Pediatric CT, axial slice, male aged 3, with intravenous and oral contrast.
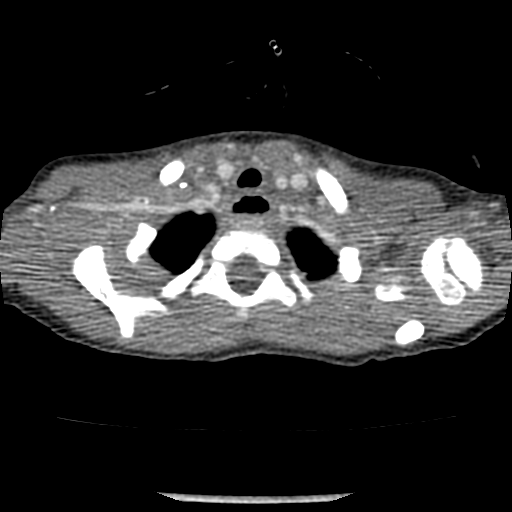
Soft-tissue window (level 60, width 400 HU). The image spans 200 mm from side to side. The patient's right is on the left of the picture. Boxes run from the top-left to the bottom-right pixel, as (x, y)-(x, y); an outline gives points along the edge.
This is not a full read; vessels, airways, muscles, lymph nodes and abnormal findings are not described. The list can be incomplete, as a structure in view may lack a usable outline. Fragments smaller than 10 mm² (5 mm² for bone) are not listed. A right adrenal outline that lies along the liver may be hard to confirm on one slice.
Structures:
Spinal canal: outline (244, 254) (255, 257) (260, 263) (262, 270) (261, 281) (256, 286) (249, 289) (235, 287) (228, 280) (228, 267) (231, 261) (236, 256)
Right lung: outline (187, 213) (197, 216) (210, 216) (213, 220) (213, 232) (197, 252) (193, 261) (182, 271) (177, 272) (158, 261) (153, 256) (151, 248) (158, 234) (167, 225) (178, 216)
Left lung: outline (300, 230) (310, 234) (333, 257) (335, 263) (333, 268) (328, 273) (319, 277) (312, 277) (310, 275) (311, 273) (307, 269) (304, 269) (299, 265) (290, 244) (290, 238) (294, 233)
Esophagus: outline (248, 190) (266, 192) (271, 195) (276, 206) (274, 213) (269, 216) (260, 218) (230, 218) (226, 216) (223, 211) (223, 205) (226, 198) (236, 192)
Bones: outline (94, 245) (102, 248) (103, 261) (107, 273) (111, 276) (109, 280) (114, 290) (121, 295) (131, 297) (151, 297) (166, 309) (164, 312) (150, 310) (144, 315) (136, 316) (130, 337) (122, 335) (119, 324) (110, 308) (95, 297) (73, 273) (74, 260) (84, 249); outline (140, 223) (147, 224) (153, 228) (156, 233) (145, 249) (145, 251) (138, 256) (138, 259) (135, 262) (132, 262) (127, 257) (126, 249) (130, 241) (136, 235) (138, 225); (160, 160)-(184, 185); (162, 257)-(203, 297); outline (231, 231) (260, 232) (273, 241) (279, 252) (279, 261) (276, 265) (265, 264) (246, 252) (234, 256) (229, 261) (223, 261) (226, 280) (230, 288) (242, 297) (250, 296) (272, 270) (294, 293) (295, 301) (292, 305) (289, 306) (279, 299) (266, 299) (248, 306) (243, 311) (245, 314) (243, 315) (239, 306) (232, 305) (216, 295) (206, 292) (193, 294) (192, 288) (212, 265) (213, 248) (221, 237) (228, 235); outline (292, 273) (294, 273) (299, 278) (299, 280) (306, 287) (307, 290) (312, 294) (308, 300) (301, 294) (302, 293) (300, 289) (294, 283) (293, 279) (290, 276); outline (319, 169) (329, 173) (337, 180) (341, 186) (347, 201) (347, 206) (343, 212) (339, 213) (336, 211) (321, 189) (316, 178) (316, 172); (339, 247)-(361, 282); (376, 285)-(404, 301); (395, 320)-(423, 344); outline (440, 237) (447, 240) (461, 238) (472, 250) (481, 267) (482, 280) (479, 288) (477, 290) (470, 287) (465, 288) (465, 294) (456, 304) (443, 303) (421, 271) (421, 260) (424, 252)
Skin surface: outline (259, 129) (290, 130) (367, 158) (431, 170) (500, 198) (510, 206) (507, 210) (511, 229) (511, 282) (507, 300) (510, 307) (490, 329) (462, 345) (408, 357) (340, 366) (272, 355) (197, 362) (111, 353) (70, 341) (1, 299) (4, 295) (0, 282) (1, 210) (50, 162) (73, 154) (142, 148) (210, 132)